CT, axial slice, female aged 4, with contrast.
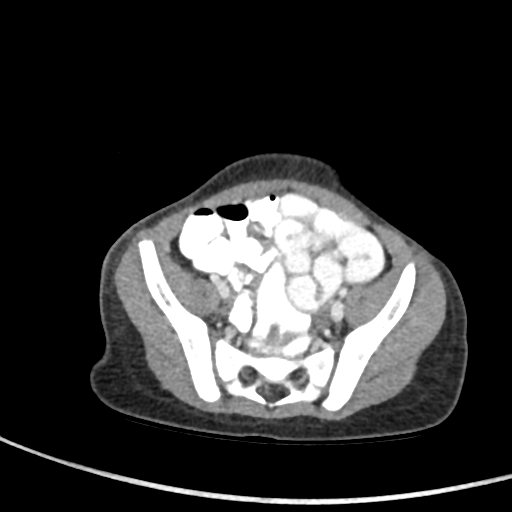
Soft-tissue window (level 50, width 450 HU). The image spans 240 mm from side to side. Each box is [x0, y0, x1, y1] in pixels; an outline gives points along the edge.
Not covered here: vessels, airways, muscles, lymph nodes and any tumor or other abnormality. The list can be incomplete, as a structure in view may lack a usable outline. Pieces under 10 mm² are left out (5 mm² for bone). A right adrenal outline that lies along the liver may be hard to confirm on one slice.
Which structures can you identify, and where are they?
[{"structure": "small bowel", "location": ["outline 269,193 297,194 338,212 379,241 386,261 377,277 361,284 343,284 311,312 293,303 287,286 289,271 283,260 275,256 259,278 252,320 243,333 228,321 236,298 233,286 216,272 197,269 181,254 178,237 187,217 200,206 213,207"]},
{"structure": "large bowel", "location": ["outline 276,258 282,262 287,271 285,288 289,301 295,308 307,312 311,316 311,327 306,332 294,333 286,338 263,338 250,335 249,332 255,320 255,295 258,285 266,268"]},
{"structure": "rectum", "location": ["outline 297,334 305,334 313,337 307,349 301,355 298,356 290,357 259,354 254,352 245,342 246,338 256,338 261,340 287,340"]},
{"structure": "gonad", "location": ["[315, 305, 328, 330]"]},
{"structure": "bone", "location": ["outline 145,239 152,241 163,276 176,299 187,311 206,325 212,371 220,394 215,401 206,401 199,396 177,332 148,289 138,245", "outline 229,335 227,341 231,346 257,358 277,356 299,361 322,351 324,344 328,345 333,350 333,364 327,381 323,386 316,387 319,393 314,399 275,404 291,392 285,382 289,382 293,388 302,392 307,387 310,382 307,368 301,364 290,371 282,381 272,381 252,365 245,364 237,372 237,380 243,388 256,384 255,392 265,403 243,395 235,395 227,388 232,381 224,381 218,374 215,358 216,342 221,339 225,340", "outline 410,263 413,264 415,270 415,279 405,311 370,356 347,401 336,410 328,410 322,404 329,395 329,387 346,337 379,313 393,293 404,268"]},
{"structure": "body surface (skin)", "location": ["outline 268,152 302,154 324,163 373,210 436,256 453,276 465,307 467,364 457,402 439,423 413,433 330,445 296,445 255,437 225,439 189,433 125,415 109,407 95,393 91,375 103,344 99,281 104,259 112,245 135,223 187,195 227,165 247,156"]}]